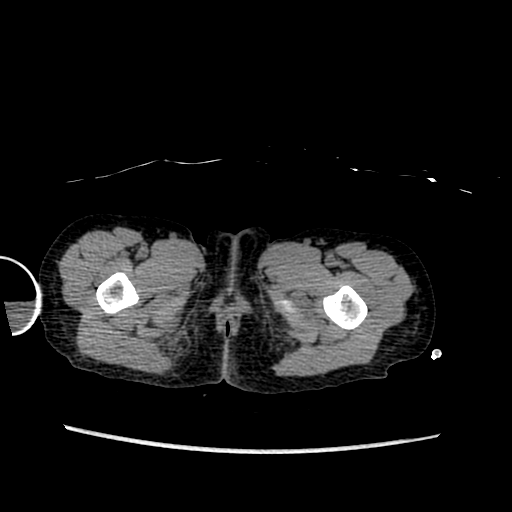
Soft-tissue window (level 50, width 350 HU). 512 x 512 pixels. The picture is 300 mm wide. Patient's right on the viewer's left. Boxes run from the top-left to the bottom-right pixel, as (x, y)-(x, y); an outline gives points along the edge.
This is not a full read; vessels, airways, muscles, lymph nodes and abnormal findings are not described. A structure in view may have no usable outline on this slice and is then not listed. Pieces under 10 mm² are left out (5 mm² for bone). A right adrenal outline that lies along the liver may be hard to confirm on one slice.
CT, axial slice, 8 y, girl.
On this slice:
Right proximal femur: outline (117, 272) (122, 272) (127, 277) (133, 286) (139, 300) (136, 303) (123, 309) (109, 312) (105, 310) (99, 303) (96, 297) (96, 290) (103, 281); 4.2 cm²
Left proximal femur: outline (344, 285) (349, 286) (362, 299) (367, 308) (367, 314) (364, 319) (352, 329) (346, 329) (337, 324) (325, 312) (322, 303) (323, 299) (326, 296) (334, 294); 4.7 cm²
Skin surface: outline (92, 214) (164, 218) (185, 227) (200, 244) (204, 244) (213, 232) (246, 228) (259, 228) (278, 237) (315, 228) (389, 236) (417, 255) (429, 277) (435, 300) (431, 345) (424, 353) (402, 361) (380, 377) (296, 393) (250, 393) (226, 386) (165, 389) (84, 371) (67, 361) (44, 335) (38, 315) (41, 282) (38, 267) (67, 226)